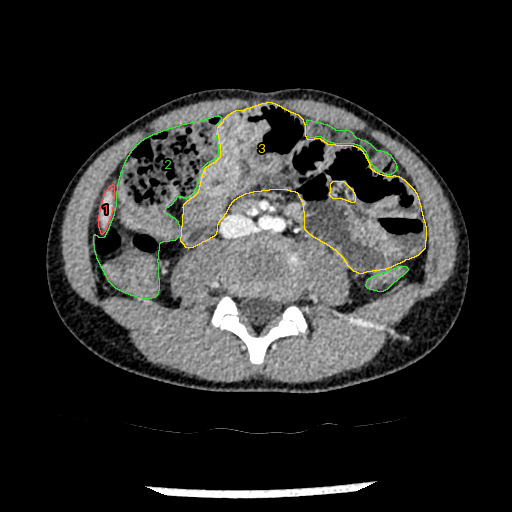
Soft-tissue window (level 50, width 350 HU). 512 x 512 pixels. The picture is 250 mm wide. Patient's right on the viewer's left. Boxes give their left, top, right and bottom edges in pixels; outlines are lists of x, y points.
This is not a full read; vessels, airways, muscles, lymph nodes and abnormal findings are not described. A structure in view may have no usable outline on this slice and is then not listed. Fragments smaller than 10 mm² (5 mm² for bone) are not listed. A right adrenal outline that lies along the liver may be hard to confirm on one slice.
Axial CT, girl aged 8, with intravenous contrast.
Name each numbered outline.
1: liver
2: large intestine
3: small intestine
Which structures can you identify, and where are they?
- Large intestine: outline (218, 115) (221, 120) (215, 126) (217, 157) (202, 168) (194, 192) (186, 198) (178, 196) (165, 209) (178, 221) (179, 235) (175, 240) (159, 244) (158, 294) (142, 298) (115, 288) (96, 258) (93, 235) (103, 237) (109, 227) (116, 205) (118, 179) (127, 156) (136, 144) (154, 133); outline (307, 119) (327, 124) (336, 130) (351, 131) (357, 138) (367, 141) (377, 150) (390, 154) (396, 163) (396, 170) (391, 174) (386, 174) (377, 170) (369, 161) (366, 152) (359, 145) (353, 143) (333, 143) (325, 140) (320, 136) (308, 137) (306, 124); outline (398, 266) (406, 266) (408, 270) (387, 289) (383, 291) (377, 291) (369, 289) (365, 286) (367, 279) (371, 276) (385, 272); 33.1 cm²
- Liver: left=98, top=184, right=114, bottom=234; 1.3 cm²
- Small intestine: outline (266, 102) (298, 114) (303, 119) (308, 139) (320, 138) (328, 144) (356, 146) (363, 151) (373, 170) (404, 179) (419, 199) (426, 226) (425, 248) (418, 255) (385, 269) (363, 273) (353, 271) (334, 249) (304, 229) (302, 202) (296, 192) (286, 189) (254, 191) (238, 197) (219, 221) (214, 236) (193, 247) (185, 247) (180, 241) (182, 207) (198, 191) (204, 168) (220, 156) (217, 127) (231, 112) with a hole (333, 181) (344, 182) (353, 191) (355, 200) (333, 198) (329, 194); 50.8 cm²
- Bones: outline (225, 297) (228, 297) (235, 304) (237, 310) (236, 315) (239, 322) (252, 337) (258, 338) (267, 335) (272, 328) (278, 325) (283, 318) (284, 312) (292, 306) (300, 311) (306, 324) (305, 330) (302, 332) (299, 331) (297, 334) (274, 339) (267, 346) (263, 360) (260, 363) (253, 363) (250, 360) (248, 348) (243, 340) (232, 331) (215, 326) (212, 322) (218, 304)
- Skin surface: outline (213, 89) (257, 92) (310, 89) (334, 94) (386, 122) (431, 163) (461, 212) (469, 246) (469, 273) (459, 314) (445, 337) (429, 353) (391, 374) (329, 391) (223, 392) (181, 387) (128, 372) (98, 357) (71, 333) (54, 306) (46, 270) (50, 227) (68, 184) (97, 148) (133, 121) (167, 102)